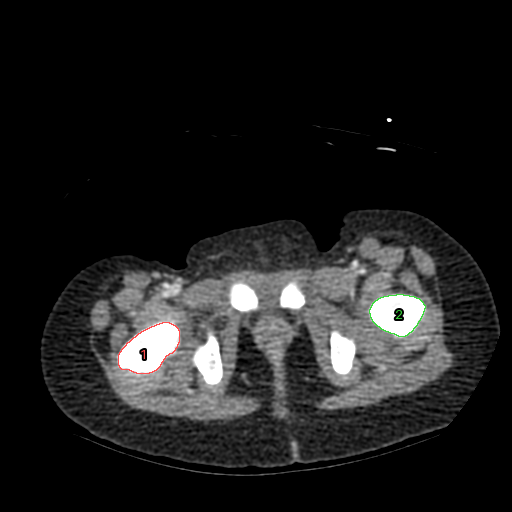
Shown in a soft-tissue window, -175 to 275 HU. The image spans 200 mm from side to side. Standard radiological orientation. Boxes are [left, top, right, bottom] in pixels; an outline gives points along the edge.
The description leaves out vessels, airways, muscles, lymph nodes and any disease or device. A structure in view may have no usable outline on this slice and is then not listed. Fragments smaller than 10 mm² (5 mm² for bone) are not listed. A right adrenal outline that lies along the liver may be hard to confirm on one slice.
Transverse CT slice, girl under 2 years old, contrast-enhanced.
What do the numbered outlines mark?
1: right proximal femur
2: left proximal femur
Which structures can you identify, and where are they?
The rectum is at [266, 340, 283, 361]. The right proximal femur is at outline 162,322 169,322 175,325 179,330 179,342 175,350 167,355 160,366 152,372 136,373 128,369 121,369 118,365 118,354 126,343 141,331. Left proximal femur: outline 396,294 414,296 419,298 425,305 423,314 417,325 405,336 398,336 381,329 372,321 369,313 369,309 375,300 383,296. Other bones at outline 210,335 215,338 218,344 218,350 222,364 222,376 216,384 208,384 205,381 193,360 197,350 201,346 206,344; [230, 283, 257, 311]; [280, 283, 304, 308]; outline 333,332 337,332 342,337 351,340 355,346 352,366 349,371 345,374 338,373 333,368 331,362 330,338. The skin surface is at outline 365,208 404,209 431,219 472,255 491,289 499,317 495,346 473,391 443,428 342,461 276,468 221,468 166,458 145,461 121,453 69,419 52,400 40,368 40,339 57,297 84,267 117,254 134,254 178,266 190,247 203,238 279,219 301,222 318,244 325,247 336,238 347,212.